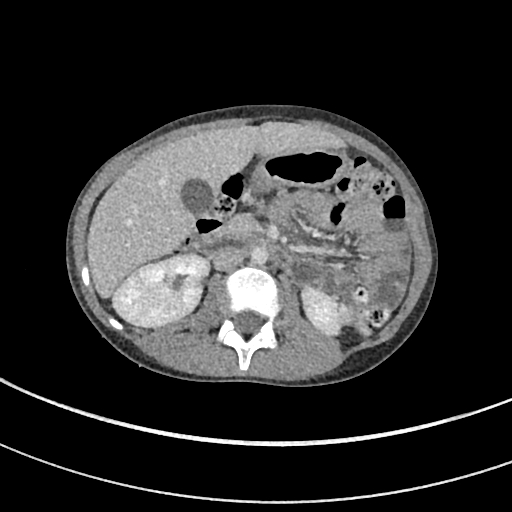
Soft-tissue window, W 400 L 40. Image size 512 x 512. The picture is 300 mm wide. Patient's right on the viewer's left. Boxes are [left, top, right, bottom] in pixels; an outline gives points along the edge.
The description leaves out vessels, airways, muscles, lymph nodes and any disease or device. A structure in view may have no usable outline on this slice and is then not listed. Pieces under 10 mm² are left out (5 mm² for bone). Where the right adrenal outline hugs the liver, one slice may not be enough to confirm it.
Pediatric CT, axial slice, 9-year-old female, with contrast.
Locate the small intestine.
Outline 297,190 374,202 384,202 398,193 404,196 411,259 405,295 397,308 392,310 376,300 369,287 362,283 342,296 311,283 296,285 291,280 287,270 294,259 354,271 358,261 369,257 358,249 361,236 357,232 321,229 309,222 297,206 291,211 292,226 287,227 271,219 267,210 273,199.
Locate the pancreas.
Outline 239,213 247,213 254,217 259,223 261,231 257,233 249,233 245,231 231,231 220,233 219,232.
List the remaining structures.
- Liver: outline 265,122 313,126 333,134 344,145 259,153 232,171 218,190 203,175 184,176 177,184 176,194 181,207 193,219 190,230 169,250 132,269 106,297 102,297 88,262 87,242 96,209 106,191 132,165 167,144 203,132 258,126
- Gallbladder: outline 193,176 207,180 213,188 215,198 214,203 209,210 199,215 195,215 189,212 182,205 179,196 179,187 182,181
- Stomach: outline 314,149 337,149 347,154 349,158 347,166 331,183 317,188 277,185 262,192 256,192 252,189 251,177 254,167 260,159 278,153
- Duodenum: outline 228,234 248,235 253,238 253,242 247,249 224,249 209,255 206,255 201,252 200,250 202,245 207,240 219,235; outline 268,245 278,246 290,256 291,260 286,268 281,268 273,261 267,248
- Large intestine: outline 238,172 244,174 246,178 245,185 235,210 228,221 208,236 195,249 173,254 170,253 192,231 196,219 206,215 213,209 225,181 229,176; outline 356,155 362,155 371,159 391,175 395,183 395,188 388,197 377,200 361,197 355,194 341,196 334,191 334,185 347,170 352,158; outline 359,286 364,287 371,299 389,312 387,321 379,329 365,338 360,337 353,328 344,326 341,322 340,316 340,307 342,302 354,289
- Right kidney: outline 182,254 196,254 209,262 209,271 200,281 201,295 193,309 175,321 154,327 134,325 123,319 112,303 112,295 117,287 140,267
- Left kidney: outline 305,286 311,286 317,289 335,303 339,315 339,332 336,335 322,333 313,325 308,318 304,310 302,301 303,288
- Bones: [82, 268, 88, 284]; [110, 319, 121, 328]; outline 244,268 261,270 270,276 276,289 277,310 271,320 275,340 274,346 256,349 251,355 247,368 241,369 236,350 219,338 224,322 226,320 231,322 234,331 247,343 270,320 268,315 255,309 245,307 235,310 231,307 232,298 227,282 231,275
- Skin surface: outline 250,104 307,106 360,124 399,156 427,205 437,248 437,271 429,303 414,330 395,351 373,368 350,379 326,385 284,387 243,381 187,381 163,375 135,363 114,348 89,320 72,289 66,264 67,226 74,204 93,174 113,155 169,122 199,112